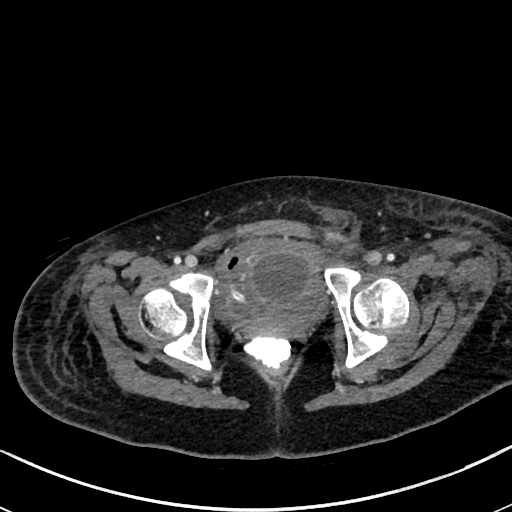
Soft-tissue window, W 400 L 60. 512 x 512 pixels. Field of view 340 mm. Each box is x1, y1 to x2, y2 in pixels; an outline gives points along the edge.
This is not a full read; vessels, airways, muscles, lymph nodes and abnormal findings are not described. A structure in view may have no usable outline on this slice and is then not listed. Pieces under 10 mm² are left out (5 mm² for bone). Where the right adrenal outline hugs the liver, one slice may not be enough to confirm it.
Axial CT, boy aged 13, contrast given.
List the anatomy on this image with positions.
| Label | Position |
|---|---|
| Right proximal femur | x1=139 y1=289 x2=186 y2=339; 8.1 cm² |
| Urinary bladder | outline [270, 237, 301, 240, 309, 244, 321, 260, 327, 308, 313, 327, 260, 324, 230, 328, 216, 316, 217, 269, 223, 257, 244, 242] with a hole [269, 250, 296, 251, 306, 256, 312, 264, 308, 291, 295, 306, 269, 306, 251, 289, 251, 264, 258, 254]; 26.2 cm² |
| Rectum | x1=243 y1=336 x2=292 y2=375; 6.5 cm² |
| Gonad (testis) | x1=323 y1=212 x2=332 y2=220 |
| Left femoral head | x1=354 y1=279 x2=408 y2=328; 9.7 cm² |
| Other bones | outline [185, 274, 202, 274, 208, 276, 213, 281, 208, 299, 209, 307, 205, 324, 205, 351, 210, 364, 208, 369, 203, 369, 169, 355, 164, 350, 167, 344, 188, 334, 194, 326, 192, 297, 187, 292, 180, 291, 171, 285, 173, 280]; outline [330, 268, 347, 268, 359, 275, 359, 280, 351, 289, 349, 296, 350, 302, 353, 305, 350, 310, 351, 319, 360, 330, 363, 331, 371, 327, 373, 329, 371, 331, 374, 334, 382, 335, 386, 339, 386, 343, 382, 348, 352, 367, 346, 365, 348, 340, 338, 303, 328, 287, 324, 276, 326, 270] |
| Skin surface | outline [271, 176, 322, 176, 410, 188, 510, 215, 510, 387, 445, 421, 385, 443, 309, 459, 243, 461, 200, 459, 162, 449, 126, 445, 62, 423, 39, 409, 26, 396, 16, 378, 12, 360, 14, 323, 26, 292, 63, 245, 210, 190] |